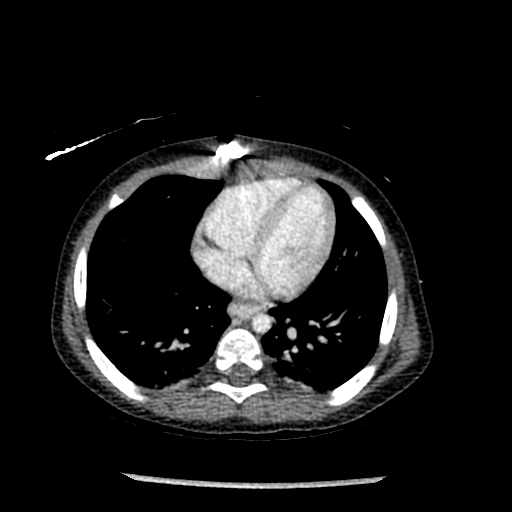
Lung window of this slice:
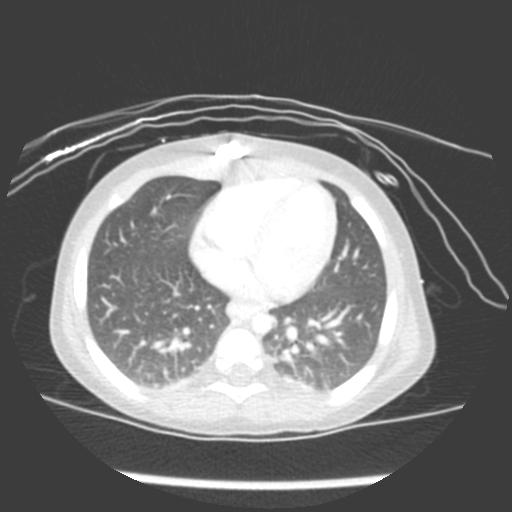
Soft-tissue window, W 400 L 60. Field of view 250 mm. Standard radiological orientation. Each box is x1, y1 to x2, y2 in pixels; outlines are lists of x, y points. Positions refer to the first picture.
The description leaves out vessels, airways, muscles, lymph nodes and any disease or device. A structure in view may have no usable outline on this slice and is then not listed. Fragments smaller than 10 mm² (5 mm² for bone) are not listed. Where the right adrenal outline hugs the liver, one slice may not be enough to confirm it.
Pediatric CT, axial slice, male, younger than 2 years, with intravenous and oral contrast.
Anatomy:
Vertebral canal: x1=226 y1=362 x2=252 y2=387
Right lung: outline [159, 176, 187, 176, 197, 180, 215, 180, 220, 184, 220, 189, 195, 222, 188, 253, 201, 276, 228, 296, 225, 313, 229, 322, 212, 352, 192, 372, 168, 378, 163, 383, 150, 384, 130, 378, 101, 349, 88, 321, 86, 302, 88, 256, 102, 221, 144, 183] with a hole [176, 335, 188, 341, 190, 347, 175, 354, 163, 354, 152, 346, 160, 340, 167, 345]
Left lung: outline [321, 180, 339, 186, 365, 220, 381, 249, 387, 276, 385, 309, 374, 353, 350, 378, 324, 391, 280, 374, 261, 341, 274, 323, 269, 311, 303, 292, 330, 254, 336, 218, 332, 198, 320, 184]
Heart: outline [292, 175, 317, 183, 330, 197, 334, 207, 335, 225, 330, 250, 315, 277, 297, 296, 283, 302, 260, 302, 239, 297, 209, 280, 190, 251, 194, 232, 208, 206, 231, 184]
Esophagus: x1=227 y1=300 x2=255 y2=322
Bone: x1=74 y1=249 x2=85 y2=306; outline [88, 339, 91, 340, 115, 368, 133, 384, 135, 387, 134, 391, 141, 396, 142, 399, 135, 399, 128, 396, 115, 386, 103, 374, 90, 354, 86, 341]; x1=110 y1=194 x2=122 y2=207; outline [218, 382, 238, 388, 250, 386, 253, 384, 262, 384, 266, 388, 252, 393, 240, 402, 238, 402, 226, 393, 212, 389, 210, 387, 211, 385]; x1=216 y1=329 x2=261 y2=370; outline [371, 366, 374, 367, 372, 375, 355, 395, 347, 401, 340, 404, 334, 405, 329, 402, 334, 397, 332, 394, 338, 387, 351, 379, 363, 369]; outline [356, 197, 362, 198, 377, 218, 383, 230, 385, 239, 384, 244, 382, 244, 378, 240, 368, 222, 353, 204, 352, 202]; x1=380 y1=293 x2=397 y2=343
Body surface (skin): outline [219, 135, 251, 136, 302, 145, 343, 160, 379, 187, 407, 233, 431, 325, 431, 357, 423, 372, 408, 387, 359, 419, 327, 429, 269, 434, 214, 435, 175, 429, 133, 417, 108, 404, 72, 374, 56, 351, 51, 314, 58, 263, 68, 230, 89, 194, 116, 168, 148, 150, 173, 142]